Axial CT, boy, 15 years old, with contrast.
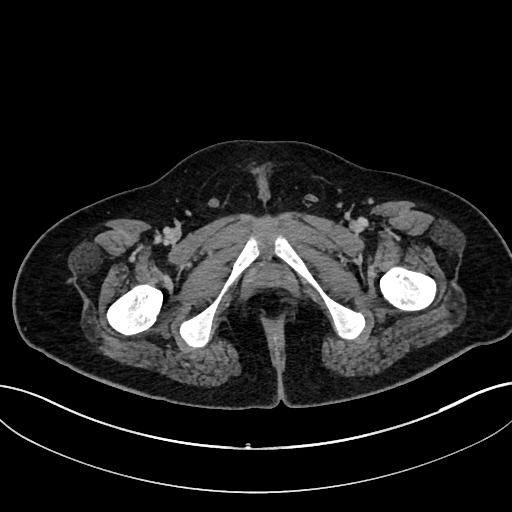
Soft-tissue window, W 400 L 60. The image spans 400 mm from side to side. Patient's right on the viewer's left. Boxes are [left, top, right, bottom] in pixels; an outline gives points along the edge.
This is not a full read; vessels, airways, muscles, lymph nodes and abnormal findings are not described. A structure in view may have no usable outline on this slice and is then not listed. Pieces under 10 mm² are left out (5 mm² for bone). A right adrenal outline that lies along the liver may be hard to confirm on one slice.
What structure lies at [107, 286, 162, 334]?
Right proximal femur.
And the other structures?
Left proximal femur: [379, 267, 435, 310]
Other bones: outline 251,239 255,240 258,253 222,294 212,318 207,341 202,346 197,347 188,344 180,334 181,325 200,314 216,300 231,275 236,260 248,241; outline 278,238 283,238 289,244 303,262 312,278 330,299 363,316 365,324 358,335 349,339 339,334 332,315 319,291 276,252 276,240
Skin surface: outline 233,140 304,142 364,168 408,176 468,201 510,246 511,334 474,347 426,375 375,395 317,407 276,405 261,409 204,409 129,393 74,371 23,339 14,320 12,293 24,258 42,234 81,208 149,184 191,154